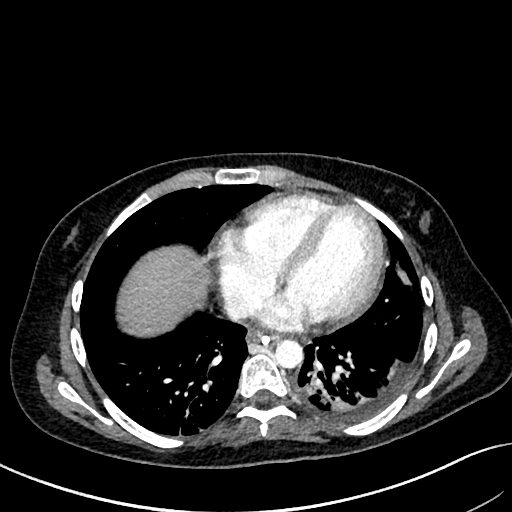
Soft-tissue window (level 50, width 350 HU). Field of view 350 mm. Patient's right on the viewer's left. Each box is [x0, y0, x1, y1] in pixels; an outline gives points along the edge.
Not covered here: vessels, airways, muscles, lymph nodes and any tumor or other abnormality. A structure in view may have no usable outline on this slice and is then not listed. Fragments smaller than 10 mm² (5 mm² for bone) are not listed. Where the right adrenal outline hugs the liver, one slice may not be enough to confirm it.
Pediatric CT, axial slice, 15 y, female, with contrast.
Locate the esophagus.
At [252, 329, 281, 351].
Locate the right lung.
Outline 232,184 260,184 265,187 265,193 222,224 200,251 185,244 170,244 146,252 127,272 117,292 117,325 123,332 137,338 152,338 169,332 198,311 239,324 246,330 247,356 233,398 222,415 191,435 158,433 128,416 107,395 91,370 79,319 84,282 104,241 139,209 176,190.
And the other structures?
Spinal canal: [252, 389, 277, 407]
Left lung: outline 383,228 391,231 403,244 418,276 423,303 422,334 410,362 393,370 387,384 375,396 362,397 351,404 327,392 319,376 322,365 318,361 302,385 298,382 298,374 304,360 304,348 315,337 352,322 376,298 388,265; [310, 394, 320, 405]
Heart: outline 283,189 318,192 351,202 369,212 381,232 386,250 386,270 381,288 361,314 332,331 291,336 266,327 251,327 230,318 216,302 211,251 213,236 241,210
Right breast: [60, 218, 87, 259]
Left breast: outline 381,187 405,189 421,197 428,204 432,212 431,232 427,235 414,226 384,197 379,190 379,188
Liver: outline 174,244 190,246 207,262 211,274 207,303 157,335 138,337 121,331 115,321 116,299 127,273 146,253
Bones: outline 61,382 66,383 85,404 102,417 110,420 112,423 107,424 103,422 80,403 72,401 63,396 58,389 58,385; outline 73,329 75,329 79,334 85,352 83,365 77,360 72,349 70,335; [71, 281, 82, 310]; outline 105,399 108,399 126,416 148,431 165,438 180,441 181,443 174,447 160,447 139,438 121,426 111,416 104,404; outline 143,194 145,194 150,200 130,214 108,234 108,230 118,216; [216, 169, 259, 183]; outline 281,405 285,406 291,411 295,415 295,417 283,414 271,417 266,422 267,429 265,435 262,435 260,430 260,425 262,423 261,421 248,415 240,417 237,415 245,407 248,406 255,408 257,410 267,411; [241, 354, 286, 397]; outline 402,395 406,397 402,406 382,426 374,431 363,435 349,434 345,431 346,429 352,426 360,424 375,417; outline 357,199 373,206 383,213 396,226 402,236 399,237 382,221 360,205 356,200; outline 463,340 469,341 470,346 468,350 460,357 452,360 444,368 437,381 427,393 421,397 417,397 416,394 422,388 429,385 432,382 438,374 438,372 449,359 455,346; [421, 277, 433, 305]; [424, 324, 437, 361]
Skin surface: outline 240,152 299,152 344,158 388,170 427,191 444,209 471,259 510,310 510,381 456,413 379,447 338,457 232,469 180,469 124,461 66,443 35,425 14,393 10,354 36,262 54,227 79,203 134,172 181,158